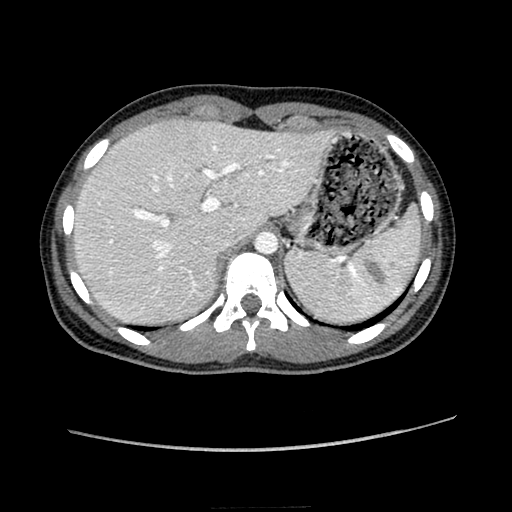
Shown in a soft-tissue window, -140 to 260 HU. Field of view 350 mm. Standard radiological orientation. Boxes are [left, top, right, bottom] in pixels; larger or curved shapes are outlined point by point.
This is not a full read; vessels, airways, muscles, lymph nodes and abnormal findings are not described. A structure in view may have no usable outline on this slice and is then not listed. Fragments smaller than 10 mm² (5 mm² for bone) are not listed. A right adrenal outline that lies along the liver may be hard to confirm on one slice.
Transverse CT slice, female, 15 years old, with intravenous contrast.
Structures:
| Structure | Location |
|---|---|
| Spinal canal | [241, 294, 261, 312] |
| Liver | outline 174,119 217,121 265,132 336,132 323,148 315,179 303,199 285,213 268,217 260,226 218,253 214,289 201,308 176,321 138,324 112,315 87,287 76,260 74,219 84,185 107,151 139,128 |
| Spleen | outline 412,203 418,209 419,251 407,282 394,299 368,317 348,323 321,319 302,304 286,275 284,256 288,251 317,252 342,265 369,240 395,224 |
| Stomach | outline 350,131 368,134 383,146 397,171 401,196 392,218 384,227 347,253 328,254 301,243 296,237 310,216 311,197 327,145 337,134 |
| Pancreas | outline 305,208 309,209 309,213 303,224 294,234 290,230 289,225 296,215 |
| Skeleton | [62, 205, 74, 234]; outline 71,272 75,272 80,277 86,287 90,301 89,303 84,301 74,288 70,277; outline 102,140 108,141 106,150 103,153 103,155 92,166 85,168 84,162 86,156 91,149; outline 120,327 127,328 137,332 148,340 149,343 146,345 141,345 129,341 122,336 118,331 118,328; outline 221,294 224,298 223,303 218,305 206,319 190,330 184,331 180,329 180,326 182,324 211,307; outline 247,252 260,255 270,263 276,282 274,298 276,299 278,294 283,292 291,306 307,321 308,325 301,326 284,313 287,329 282,331 270,327 271,322 257,314 261,307 260,298 253,292 249,292 240,300 245,315 235,319 228,329 219,332 216,330 214,322 228,298 225,287 228,267 234,258; outline 244,320 249,322 250,325 256,320 258,322 254,330 255,348 252,350 248,350 246,348 248,342 248,334 242,323; outline 376,324 383,324 384,327 376,336 370,340 358,344 350,343 348,341 354,334; outline 389,135 395,136 400,139 411,150 413,155 413,160 411,162 406,161 394,150 387,138; outline 426,259 430,261 430,268 428,274 421,286 415,291 415,277 422,262; [420, 192, 433, 220] |
| Outer skin contour | outline 188,84 311,86 340,90 377,105 413,136 441,177 455,228 453,263 445,292 434,315 413,340 384,357 321,373 192,375 153,369 93,351 66,332 52,310 40,256 40,229 52,190 77,149 115,112 152,92 |